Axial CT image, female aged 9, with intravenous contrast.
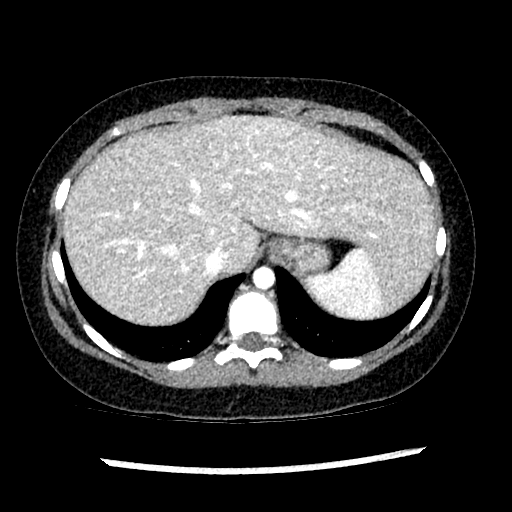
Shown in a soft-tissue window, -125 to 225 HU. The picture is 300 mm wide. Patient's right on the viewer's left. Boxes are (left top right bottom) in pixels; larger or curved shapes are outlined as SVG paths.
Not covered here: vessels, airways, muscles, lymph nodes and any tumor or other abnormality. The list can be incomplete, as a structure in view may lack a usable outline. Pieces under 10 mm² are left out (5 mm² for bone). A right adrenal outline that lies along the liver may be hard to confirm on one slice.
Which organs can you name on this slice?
Spinal canal, right lung, left lung, esophagus, liver, spleen and stomach.
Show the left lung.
Outline M278 268L284 270L299 285L322 314L346 322L385 320L413 302L422 291L425 293L411 318L382 345L354 355H320L297 341L282 320L276 278Z.
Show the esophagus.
At (269 238 298 258).
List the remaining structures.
Spinal canal: (243 331 262 350)
Right lung: outline M68 268L81 291L96 306L118 320L142 328H171L187 322L198 311L215 284L235 276L243 277L231 292L221 326L203 348L176 359H145L109 339L84 316L70 290Z
Liver: outline M236 115L271 116L297 122L359 148L399 160L419 177L431 201L432 253L422 285L405 304L380 317L385 309V293L375 263L363 245L343 238L306 237L260 228L256 229L259 233L258 246L248 263L239 270L216 274L194 310L178 322L144 325L129 321L104 308L84 290L70 265L64 221L70 191L87 165L130 136L173 131Z
Spleen: outline M354 248H362L367 252L383 294L382 310L370 319H351L334 315L318 302L306 283L308 276L330 271Z
Stomach: (294 241 331 273)
Skeleton: (51 251 64 281); (55 179 70 208); outline M84 325H87L96 331L120 356H116L100 347L87 334Z; (113 128 119 134); (168 358 193 370); outline M233 343L239 348L251 352L272 347L277 349L281 354V358L276 359L274 357H265L261 359L255 367L250 366L242 357H233L222 364L216 362V356Z; (229 293 277 339); (329 359 360 369); (410 296 431 328); (420 162 433 185); (435 228 446 255)
Outer skin contour: outline M185 76H287L356 84L402 105L437 140L452 162L469 201L475 233V264L469 299L453 338L434 366L409 389L389 399L323 417L212 423L130 413L103 405L73 387L48 362L30 329L16 269L18 223L30 182L57 139L94 105L133 86Z